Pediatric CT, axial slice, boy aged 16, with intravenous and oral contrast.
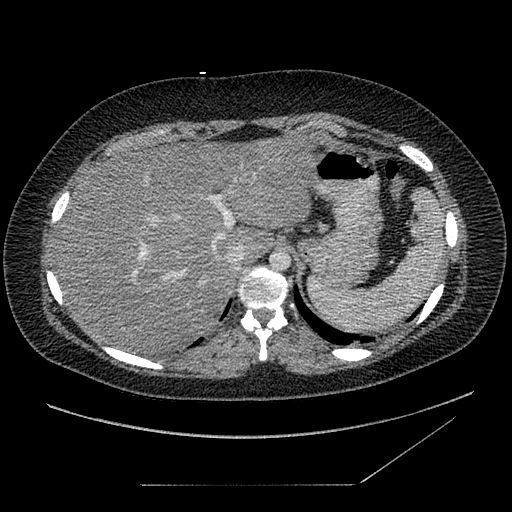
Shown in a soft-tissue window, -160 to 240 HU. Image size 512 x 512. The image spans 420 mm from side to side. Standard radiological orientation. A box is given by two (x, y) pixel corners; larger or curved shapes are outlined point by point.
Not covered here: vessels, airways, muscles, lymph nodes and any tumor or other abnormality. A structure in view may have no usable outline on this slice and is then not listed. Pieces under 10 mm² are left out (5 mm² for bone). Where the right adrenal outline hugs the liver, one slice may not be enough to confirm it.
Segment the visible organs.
The vertebral canal is at (254, 308)-(273, 322). Left lung at outline (296, 293) (299, 295) (306, 307) (314, 315) (328, 326) (344, 334) (350, 334) (352, 336) (350, 340) (346, 343) (333, 343) (324, 338) (310, 325) (299, 311) (295, 299). Liver at outline (304, 126) (315, 129) (321, 137) (307, 165) (309, 211) (302, 219) (269, 231) (267, 249) (241, 265) (219, 317) (204, 333) (169, 357) (152, 359) (106, 343) (73, 313) (54, 271) (50, 246) (54, 229) (70, 202) (76, 184) (88, 168) (114, 154) (176, 141) (256, 140) (282, 136). Spleen: outline (418, 187) (428, 189) (434, 196) (443, 226) (439, 268) (419, 304) (403, 319) (383, 328) (348, 325) (319, 312) (311, 303) (306, 289) (306, 279) (310, 274) (336, 288) (363, 289) (383, 280) (401, 261) (411, 245) (412, 194). Stomach: outline (334, 147) (351, 148) (371, 158) (378, 174) (379, 203) (383, 212) (375, 268) (368, 279) (352, 286) (337, 285) (320, 277) (304, 263) (296, 249) (296, 241) (301, 236) (321, 237) (332, 230) (332, 210) (314, 193) (311, 177) (317, 160). Large bowel at (383, 157)-(409, 205). Bone: outline (50, 272) (55, 277) (61, 291) (60, 302) (55, 298) (48, 284) (48, 273); outline (64, 194) (67, 194) (68, 197) (67, 204) (61, 216) (58, 219) (54, 220) (52, 218) (54, 207) (57, 201); outline (107, 348) (113, 348) (143, 358) (158, 364) (160, 367) (145, 367) (121, 361) (109, 354) (106, 350); outline (260, 268) (265, 268) (277, 274) (280, 274) (287, 283) (284, 289) (285, 295) (279, 306) (287, 322) (278, 329) (273, 328) (271, 330) (271, 333) (265, 341) (267, 355) (264, 359) (260, 358) (260, 341) (255, 332) (255, 329) (246, 329) (241, 320) (250, 310) (253, 317) (259, 323) (259, 326) (265, 330) (268, 327) (268, 323) (274, 317) (275, 310) (265, 305) (261, 305) (259, 307) (252, 307) (250, 305) (266, 304) (273, 301) (280, 296) (283, 289) (275, 282) (272, 282) (268, 279) (255, 277) (252, 273); (333, 348)-(369, 361); outline (403, 146) (408, 146) (421, 152) (431, 163) (431, 169) (427, 170) (415, 162) (401, 149); outline (440, 285) (443, 287) (443, 289) (439, 299) (430, 312) (422, 320) (419, 321) (420, 315) (428, 298) (432, 292); (446, 213)-(457, 245). The body surface (skin) is at outline (299, 68) (356, 76) (409, 96) (443, 121) (479, 162) (499, 201) (507, 237) (507, 256) (497, 299) (478, 334) (445, 359) (376, 387) (328, 397) (270, 403) (207, 403) (141, 397) (67, 371) (38, 353) (24, 337) (12, 314) (2, 278) (1, 249) (22, 189) (62, 134) (99, 102) (148, 82) (185, 76) (237, 76).